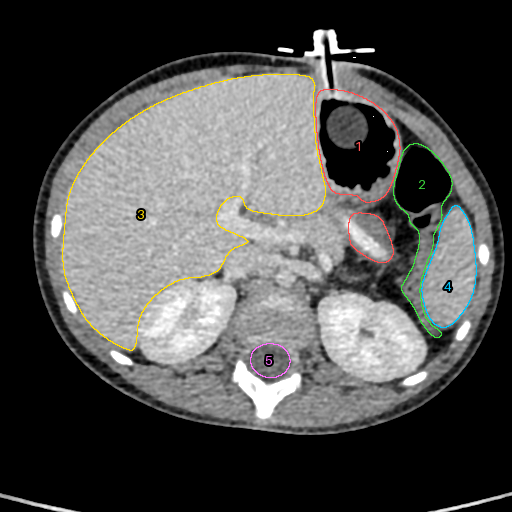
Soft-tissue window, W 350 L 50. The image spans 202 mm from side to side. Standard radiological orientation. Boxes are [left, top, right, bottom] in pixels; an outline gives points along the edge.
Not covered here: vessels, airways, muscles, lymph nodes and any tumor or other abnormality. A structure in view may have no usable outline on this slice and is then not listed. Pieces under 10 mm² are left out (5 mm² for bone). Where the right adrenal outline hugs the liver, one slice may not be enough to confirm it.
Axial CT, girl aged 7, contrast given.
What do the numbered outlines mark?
1: stomach
2: large intestine
3: liver
4: spleen
5: spinal canal
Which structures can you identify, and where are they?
The liver is at outline 262,74 299,74 309,76 314,82 315,142 325,185 322,205 304,215 278,215 252,211 246,208 239,196 228,198 217,212 217,223 248,241 232,249 217,271 180,279 156,294 141,313 132,350 113,343 85,319 64,275 62,248 66,204 78,172 112,132 150,106 214,82; 66.7 cm². Right kidney at outline 185,280 219,280 228,283 235,291 232,311 216,338 199,354 179,362 152,359 144,354 139,343 142,316 160,293; 9.3 cm². Spinal canal at outline 266,343 273,343 282,346 289,355 290,362 288,368 284,373 276,377 265,377 258,374 252,368 250,363 252,351 256,347. The pancreas is at outline 319,213 328,214 335,221 343,236 344,253 342,259 338,263 334,261 333,257 329,253 315,249 307,236 294,226 298,220; 2.3 cm². Stomach: outline 323,89 344,90 362,96 381,108 393,122 399,138 399,156 391,185 380,199 365,202 356,195 339,194 330,189 320,160 316,132 315,102 318,92; outline 358,212 374,214 383,221 393,248 393,254 388,261 374,261 357,251 350,244 348,222 350,216 353,213; 14.5 cm². Left kidney: outline 344,293 389,302 409,318 426,346 423,359 412,371 392,379 368,380 349,373 331,358 322,338 318,306 323,299; 11.1 cm². Duodenum at [330, 205, 352, 228]. Small intestine at [336, 265, 362, 282]. Large intestine at outline 413,143 431,150 443,163 452,181 451,191 441,206 441,220 433,235 431,253 419,289 425,316 441,332 439,337 434,337 427,331 401,290 414,262 419,234 410,223 408,215 396,203 393,186 402,152; 8.2 cm². The spleen is at outline 454,205 463,211 471,228 476,264 475,284 471,298 459,317 452,324 440,327 432,322 426,312 421,288 436,247 440,227; 7.2 cm². The bones are at [51, 215, 61, 236]; [64, 292, 76, 312]; [111, 351, 131, 364]; outline 239,361 245,365 246,369 251,374 268,386 289,378 295,373 299,375 299,383 292,392 285,395 273,407 268,417 261,418 257,415 257,407 253,399 241,388 238,382 234,380 236,364; [404, 372, 426, 385]; [456, 322, 469, 339]; [478, 244, 488, 264]. Skin surface: outline 226,50 267,52 283,58 321,58 327,62 336,60 378,68 426,100 455,133 483,173 497,205 507,246 507,265 499,298 485,335 469,362 444,389 416,409 384,423 327,435 292,435 190,421 149,407 109,385 70,350 56,330 40,292 32,247 38,193 56,151 87,114 128,82 173,60.